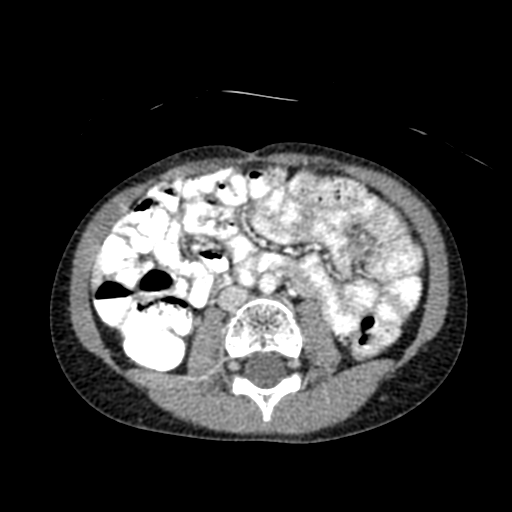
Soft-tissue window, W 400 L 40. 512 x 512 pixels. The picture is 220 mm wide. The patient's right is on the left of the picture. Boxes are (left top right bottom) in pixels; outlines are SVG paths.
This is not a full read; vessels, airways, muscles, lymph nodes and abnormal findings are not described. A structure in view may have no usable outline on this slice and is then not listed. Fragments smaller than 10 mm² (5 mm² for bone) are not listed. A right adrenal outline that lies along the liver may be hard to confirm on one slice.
Axial CT image, boy, 5 years old, IV and oral contrast given.
Outlined structures:
The liver is at (91 258 101 288). Small intestine: outline M225 165L260 168L270 187L283 188L290 198L310 208L353 210L363 206L373 193L390 202L415 235L422 254L421 295L417 307L406 321L400 325L375 311H366L353 322L348 343L344 346L320 307L312 299L302 297L285 274L276 269L262 274L251 286L244 285L229 271H223L214 280L207 302L201 308L177 292L176 279L165 266L145 268L134 287L104 273L101 249L105 239L115 222L148 188L162 181L194 176Z. Large intestine at outline M152 268H163L170 273L175 293L188 302L193 311L183 359L177 367L166 372L135 362L117 342L95 307L98 288L107 278L133 290L143 273Z; outline M269 165L279 166L287 171L301 169L317 175L351 178L365 185L368 189V195L362 204L348 209H330L308 205L294 198L286 187L274 186L267 182L265 169Z; (350 313 399 361). Bones at outline M261 298L278 301L291 313L302 337L297 357L288 356L276 350L268 353L254 350L236 357L229 354L225 345L228 325L239 309L249 302Z; outline M295 374L300 379L299 388L294 392L287 393L278 400L273 406L269 419L267 421L264 420L263 413L260 407L253 399L246 394H236L232 390V385L235 378L237 377L248 380L258 388L269 389L275 387L282 380L289 378Z. The skin surface is at outline M281 142L327 146L383 165L416 187L442 215L459 252L467 296L463 341L447 376L426 399L405 414L360 433L320 442L185 437L133 427L95 409L64 374L50 332V297L54 278L63 252L80 221L114 186L177 152L208 145L256 148Z.